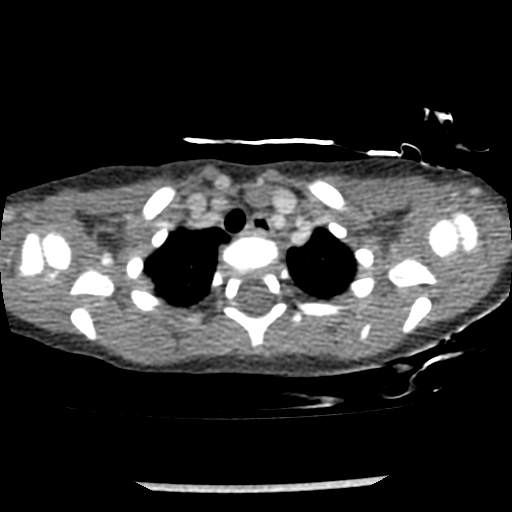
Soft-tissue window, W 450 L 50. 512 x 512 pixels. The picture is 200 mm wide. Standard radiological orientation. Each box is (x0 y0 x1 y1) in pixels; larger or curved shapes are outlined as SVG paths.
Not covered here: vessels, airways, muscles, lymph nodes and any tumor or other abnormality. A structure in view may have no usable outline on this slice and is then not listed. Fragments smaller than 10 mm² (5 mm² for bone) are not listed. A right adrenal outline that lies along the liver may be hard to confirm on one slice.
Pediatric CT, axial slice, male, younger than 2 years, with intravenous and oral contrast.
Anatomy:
Right lung: outline M208 228H217L228 237L217 246L211 280L205 292L196 300L189 303H173L160 293L158 285L146 271V262L175 231L179 229L197 231Z; about 6.3 cm² on this slice
Spinal canal: (236 278 274 315)
Esophagus: (248 214 271 233)
Left lung: outline M318 228L327 231L342 243L350 251L355 263L353 275L345 287L328 296L315 295L300 287L292 277L287 261L289 252L292 249L302 248Z; about 4.9 cm² on this slice
Skeleton: (20 233 70 275); (70 270 113 296); (70 308 96 339); (126 256 142 278); (132 290 158 310); (143 187 174 219); (151 227 167 246); (213 272 221 285); (223 235 277 275); outline M279 303L284 304L285 309L267 326L263 332L262 342L257 345L252 344V340L250 338L248 331L234 319L229 317L224 311L225 308L232 307L248 317L260 318L269 313L272 308Z; (225 277 241 298); (263 274 279 293); (300 303 340 315); (309 181 344 209); (328 222 346 237); (351 277 373 297); (355 248 373 268); (389 259 436 287); (403 296 431 331); (428 213 477 257)
Outer skin contour: outline M372 156L400 157L466 170L488 183L505 203L511 241V271L505 298L487 314L431 347L381 366L333 375L276 376L236 369L217 373L147 372L117 367L96 357L52 347L15 332L10 325L0 270V241L6 203L15 192L106 166H157L208 158L252 165L285 160H358Z